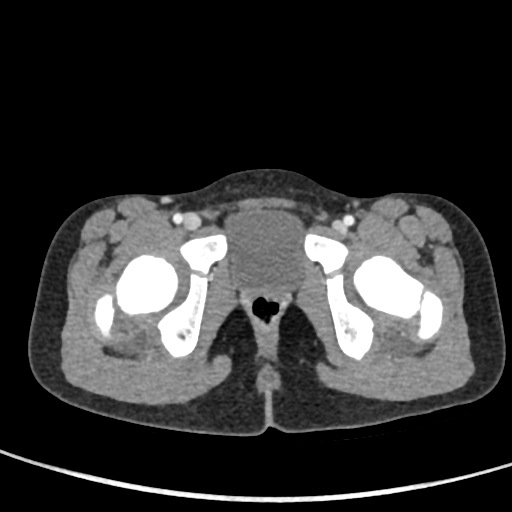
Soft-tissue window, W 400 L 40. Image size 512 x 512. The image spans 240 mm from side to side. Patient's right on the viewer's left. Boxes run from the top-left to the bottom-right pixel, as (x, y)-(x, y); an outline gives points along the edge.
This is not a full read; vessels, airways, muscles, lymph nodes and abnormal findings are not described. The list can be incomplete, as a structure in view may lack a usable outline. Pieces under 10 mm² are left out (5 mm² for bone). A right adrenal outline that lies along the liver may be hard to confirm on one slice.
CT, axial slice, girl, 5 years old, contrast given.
Anatomy:
[{"structure": "right proximal femur", "location": ["outline (140, 255) (159, 257) (173, 267) (178, 282) (175, 295) (167, 307) (156, 312) (127, 314) (115, 310) (112, 315) (110, 334) (105, 337) (100, 332) (94, 317) (96, 302) (118, 283) (126, 265)"]},
{"structure": "urinary bladder", "location": ["outline (247, 210) (285, 212) (301, 222) (307, 265) (298, 288) (244, 288) (233, 281) (229, 259) (230, 241) (225, 221) (231, 214)"]},
{"structure": "rectum", "location": ["outline (256, 294) (266, 294) (274, 296) (278, 298) (281, 302) (281, 312) (274, 323) (268, 329) (264, 329) (261, 327) (254, 320) (249, 312) (248, 306) (252, 298)"]},
{"structure": "left proximal femur", "location": ["outline (374, 256) (391, 258) (441, 300) (443, 304) (441, 324) (431, 338) (422, 340) (417, 335) (420, 324) (419, 313) (403, 318) (371, 307) (364, 302) (352, 279) (357, 268)"]},
{"structure": "other bones", "location": ["outline (192, 274) (207, 279) (206, 295) (198, 337) (194, 348) (189, 353) (184, 356) (174, 356) (164, 345) (158, 324) (168, 313) (185, 301) (189, 293) (190, 277)", "outline (213, 235) (222, 235) (225, 237) (226, 251) (223, 257) (211, 263) (206, 273) (193, 269) (182, 255) (180, 248) (191, 240)", "outline (308, 234) (314, 234) (335, 240) (342, 244) (346, 248) (347, 254) (341, 266) (333, 271) (326, 273) (324, 271) (324, 267) (319, 261) (310, 259) (306, 253) (304, 246) (305, 239)", "outline (336, 275) (342, 276) (343, 292) (347, 302) (366, 314) (373, 324) (370, 346) (359, 359) (346, 354) (338, 343) (328, 301) (326, 283) (328, 279)"]},
{"structure": "outer skin contour", "location": ["outline (267, 168) (296, 172) (351, 195) (423, 193) (443, 198) (459, 208) (480, 233) (495, 278) (507, 341) (505, 365) (495, 385) (470, 403) (380, 425) (252, 436) (188, 433) (129, 423) (74, 407) (42, 387) (32, 371) (28, 354) (31, 317) (48, 248) (62, 223) (74, 211) (108, 196) (184, 192) (229, 174)"]}]